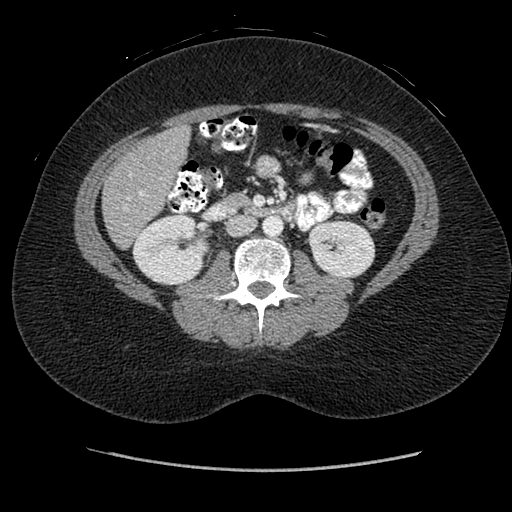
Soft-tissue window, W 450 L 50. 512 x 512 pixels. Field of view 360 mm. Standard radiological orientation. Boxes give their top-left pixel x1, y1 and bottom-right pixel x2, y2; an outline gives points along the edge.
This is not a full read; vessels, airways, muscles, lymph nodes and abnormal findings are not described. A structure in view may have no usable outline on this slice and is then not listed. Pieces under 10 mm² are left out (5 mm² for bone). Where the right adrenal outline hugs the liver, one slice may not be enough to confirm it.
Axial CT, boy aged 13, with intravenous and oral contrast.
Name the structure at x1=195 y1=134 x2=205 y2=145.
Gallbladder.
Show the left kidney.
Outline [332, 221, 353, 222, 369, 234, 373, 242, 374, 256, 369, 266, 360, 274, 352, 277, 333, 275, 323, 270, 315, 261, 309, 243, 310, 231, 318, 224].
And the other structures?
- Liver: outline [185, 124, 190, 127, 187, 153, 171, 182, 163, 206, 141, 228, 131, 244, 121, 249, 108, 233, 102, 210, 103, 187, 110, 171, 142, 142]
- Right kidney: outline [173, 215, 189, 216, 195, 222, 194, 228, 182, 234, 173, 247, 183, 250, 198, 238, 203, 238, 208, 244, 208, 250, 202, 257, 201, 268, 191, 279, 183, 283, 165, 284, 154, 281, 141, 271, 134, 259, 133, 248, 136, 238, 146, 227, 156, 220]
- Large bowel: x1=167 y1=159 x2=222 y2=213; x1=199 y1=114 x2=257 y2=153; x1=224 y1=165 x2=228 y2=174; outline [287, 124, 292, 124, 306, 129, 312, 138, 319, 137, 326, 142, 332, 140, 343, 140, 347, 142, 353, 148, 353, 156, 350, 162, 334, 176, 328, 176, 326, 170, 316, 164, 304, 147, 299, 148, 293, 141, 285, 141, 282, 138, 280, 132, 281, 128]; x1=359 y1=197 x2=385 y2=229
- Duodenum: x1=201 y1=202 x2=238 y2=221; x1=244 y1=207 x2=278 y2=216
- Pancreas: x1=222 y1=193 x2=252 y2=206
- Vertebral canal: x1=250 y1=281 x2=272 y2=297
- Small bowel: x1=254 y1=154 x2=281 y2=178; outline [357, 148, 365, 156, 374, 184, 366, 191, 367, 202, 365, 205, 355, 213, 335, 211, 330, 217, 314, 224, 307, 231, 300, 230, 295, 223, 286, 221, 282, 217, 280, 207, 299, 193, 303, 194, 314, 190, 330, 202, 335, 191, 349, 190, 350, 188, 340, 181, 338, 175, 352, 162]; x1=297 y1=170 x2=315 y2=186
- Bone: outline [248, 240, 275, 242, 286, 250, 289, 256, 289, 270, 282, 283, 287, 292, 297, 296, 282, 298, 277, 305, 268, 304, 264, 308, 261, 330, 258, 325, 257, 308, 253, 304, 249, 302, 241, 304, 234, 298, 216, 299, 216, 297, 228, 294, 238, 287, 239, 281, 234, 266, 235, 256, 239, 247] with a hole [257, 279, 264, 279, 275, 286, 275, 289, 263, 299, 257, 298, 247, 289, 247, 286]
- Body surface (skin): outline [246, 34, 317, 42, 387, 73, 439, 118, 461, 150, 497, 218, 510, 246, 511, 256, 510, 294, 499, 332, 479, 366, 438, 399, 393, 415, 346, 419, 317, 413, 271, 395, 252, 395, 198, 419, 170, 425, 148, 425, 126, 421, 82, 403, 42, 370, 24, 344, 12, 305, 14, 258, 40, 177, 61, 138, 107, 87, 145, 61, 190, 44]